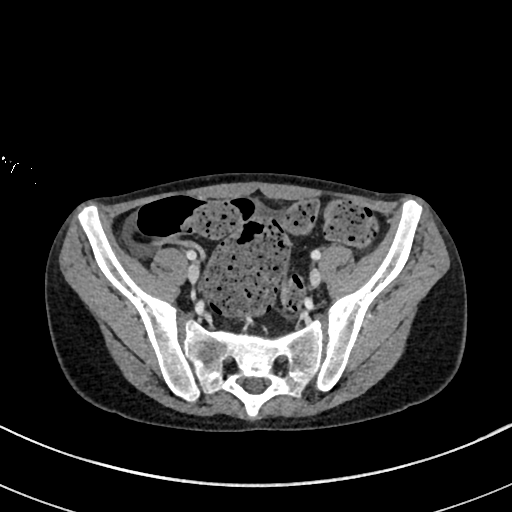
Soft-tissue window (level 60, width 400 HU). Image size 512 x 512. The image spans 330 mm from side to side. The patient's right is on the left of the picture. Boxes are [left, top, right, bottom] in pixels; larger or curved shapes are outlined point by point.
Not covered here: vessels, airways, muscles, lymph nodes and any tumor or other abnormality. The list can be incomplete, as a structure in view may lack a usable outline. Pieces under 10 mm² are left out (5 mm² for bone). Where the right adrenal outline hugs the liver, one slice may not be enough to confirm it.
Transverse CT slice, 5-year-old boy, with contrast.
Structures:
- Large intestine: outline 171,194 208,200 248,197 257,205 257,216 278,219 289,205 300,200 318,199 319,210 311,230 306,234 287,234 292,254 285,273 289,276 297,272 304,282 305,296 301,307 288,309 276,296 271,309 264,315 232,318 211,309 202,296 199,281 218,242 199,233 181,237 203,248 205,257 202,259 191,247 154,244 136,227 136,212 143,204; [322, 199, 378, 248]
- Skeleton: outline 88,206 96,208 108,243 133,282 142,291 175,309 177,341 199,392 193,400 176,394 170,388 162,374 139,312 100,269 78,217; outline 316,320 321,330 317,369 300,393 276,394 266,400 255,415 250,415 245,404 230,391 220,388 210,392 196,373 190,356 186,355 184,342 188,322 191,325 195,322 208,332 277,340 302,330 with a hole 223,355 233,355 246,376 266,376 272,381 271,385 263,393 252,395 235,382 236,375 223,383 218,371 with a hole 278,355 289,360 289,370 283,378 275,376 269,365; outline 409,200 418,204 421,212 408,257 399,273 369,304 339,378 329,389 322,390 317,386 317,382 330,340 330,308 340,298 362,287 376,272 391,247 403,205
- Outer skin contour: outline 226,172 294,174 375,192 408,193 424,200 449,232 465,278 466,341 461,361 450,381 425,401 385,417 334,428 272,433 197,432 145,425 101,409 82,397 58,364 45,309 46,262 62,224 77,206 93,198